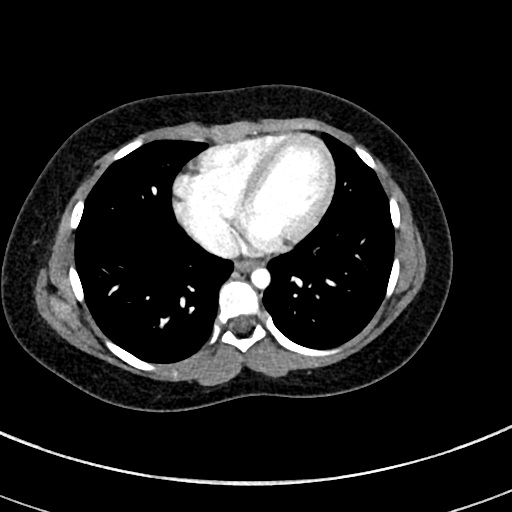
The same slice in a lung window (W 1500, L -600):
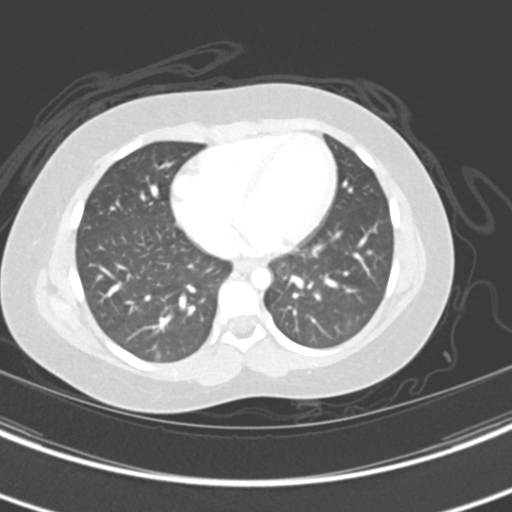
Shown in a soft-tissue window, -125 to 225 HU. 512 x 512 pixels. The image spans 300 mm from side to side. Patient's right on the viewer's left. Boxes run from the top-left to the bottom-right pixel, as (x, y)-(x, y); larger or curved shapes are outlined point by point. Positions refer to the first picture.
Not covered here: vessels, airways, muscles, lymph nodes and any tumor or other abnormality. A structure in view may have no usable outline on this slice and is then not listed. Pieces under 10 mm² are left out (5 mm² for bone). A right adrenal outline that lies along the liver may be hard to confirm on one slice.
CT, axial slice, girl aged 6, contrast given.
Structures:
The right lung is at outline (161, 140) (204, 145) (174, 176) (169, 191) (171, 211) (175, 223) (194, 244) (208, 254) (231, 263) (230, 273) (217, 290) (217, 308) (207, 338) (196, 351) (176, 361) (147, 361) (113, 341) (101, 329) (86, 302) (76, 266) (76, 231) (92, 189) (115, 162) (151, 142) with a hole (151, 185) (158, 189) (156, 196) (149, 190) with a hole (119, 281) (122, 283) (120, 288) (107, 296) (107, 291) with a hole (182, 294) (187, 305) (196, 307) (190, 316) (177, 304) with a hole (168, 314) (172, 317) (163, 330) (151, 327) (159, 322) (160, 316); 75.3 cm². The heart is at outline (287, 132) (311, 134) (326, 146) (332, 157) (334, 188) (321, 217) (292, 247) (278, 255) (225, 258) (205, 249) (182, 227) (174, 213) (172, 185) (177, 174) (199, 153) (218, 144); 55.6 cm². The spinal canal is at (231, 315)-(251, 335). The esophagus is at (235, 259)-(261, 273); 1.1 cm². Left lung at outline (325, 135) (351, 149) (375, 174) (389, 206) (393, 257) (383, 298) (370, 319) (342, 343) (320, 348) (301, 345) (287, 337) (266, 308) (264, 293) (273, 279) (269, 263) (296, 251) (320, 224) (334, 198) (336, 162) (324, 140) with a hole (291, 275) (300, 277) (304, 286) (299, 288) (290, 282) with a hole (326, 276) (338, 285) (332, 288) (325, 284) (323, 279); 53.1 cm². The bones are at (69, 268)-(82, 300); (70, 202)-(83, 227); outline (108, 343) (119, 347) (139, 360) (152, 366) (152, 368) (141, 369) (131, 365) (116, 355) (109, 348) (107, 344); (114, 141)-(140, 158); (212, 326)-(219, 341); (219, 282)-(257, 322); outline (258, 325) (264, 331) (264, 335) (256, 340) (245, 351) (242, 351) (235, 345) (227, 343) (222, 340) (224, 334) (228, 331) (236, 339) (239, 340) (250, 338); outline (268, 317) (271, 318) (271, 322) (277, 330) (293, 343) (311, 350) (329, 353) (323, 355) (306, 355) (288, 349) (277, 340) (268, 328) (266, 324); (356, 148)-(374, 167); (387, 260)-(399, 294); (390, 199)-(399, 226). Skin surface: outline (263, 84) (314, 88) (362, 107) (392, 129) (425, 170) (447, 220) (453, 264) (443, 308) (419, 349) (389, 375) (345, 393) (320, 397) (252, 395) (172, 412) (129, 409) (102, 401) (34, 359) (17, 341) (1, 314) (1, 253) (28, 193) (57, 149) (88, 121) (134, 100).